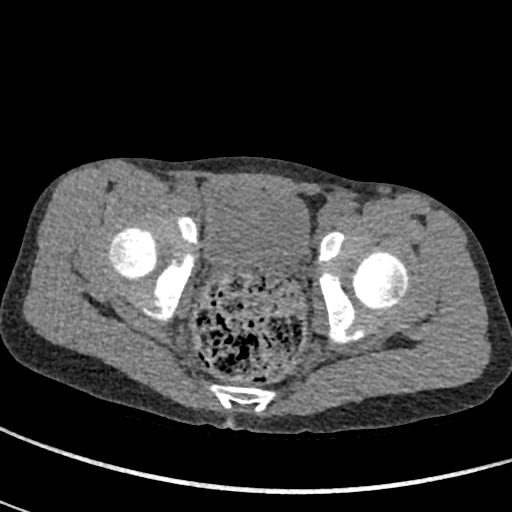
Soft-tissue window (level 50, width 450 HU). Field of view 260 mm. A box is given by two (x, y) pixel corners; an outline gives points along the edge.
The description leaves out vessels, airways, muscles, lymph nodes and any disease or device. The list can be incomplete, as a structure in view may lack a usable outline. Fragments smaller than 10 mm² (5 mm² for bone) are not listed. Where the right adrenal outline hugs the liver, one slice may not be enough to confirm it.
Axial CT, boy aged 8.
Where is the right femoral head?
At (109, 227)-(156, 278).
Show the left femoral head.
Outline (378, 251) (393, 254) (405, 267) (408, 277) (407, 287) (400, 300) (392, 307) (381, 310) (372, 309) (364, 305) (357, 297) (352, 284) (352, 277) (361, 261) (368, 255).
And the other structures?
- Urinary bladder: outline (203, 182) (301, 199) (309, 214) (305, 252) (293, 260) (224, 258) (204, 254) (206, 207) (201, 188)
- Rectum: outline (236, 262) (282, 266) (296, 276) (305, 293) (309, 326) (302, 357) (284, 379) (271, 385) (245, 386) (218, 381) (199, 366) (192, 350) (189, 317) (196, 291) (212, 270)
- Other bones: outline (187, 254) (193, 258) (193, 264) (180, 293) (177, 304) (171, 315) (165, 319) (161, 319) (148, 314) (144, 309) (153, 314) (160, 313) (162, 309) (155, 303) (158, 299) (154, 293) (158, 278) (172, 264) (173, 261) (179, 267); (178, 217)-(196, 242); outline (214, 385) (256, 388) (262, 391) (272, 392) (274, 395) (267, 402) (264, 408) (259, 411) (256, 410) (256, 407) (260, 403) (258, 401) (241, 403) (236, 400) (229, 399) (228, 401) (230, 407) (227, 408) (221, 403) (216, 393) (211, 389) (211, 387); (319, 232)-(344, 260); outline (325, 273) (337, 277) (339, 286) (347, 297) (354, 311) (354, 317) (344, 331) (345, 334) (347, 336) (352, 336) (360, 330) (363, 333) (360, 337) (342, 342) (336, 341) (330, 336) (331, 327) (329, 323) (328, 310) (320, 284) (320, 278)
- Skin surface: outline (227, 156) (286, 160) (356, 180) (405, 186) (431, 196) (454, 211) (481, 245) (501, 300) (510, 313) (510, 379) (480, 404) (442, 417) (380, 429) (281, 435) (190, 425) (103, 401) (35, 373) (1, 346) (1, 288) (16, 259) (32, 208) (50, 183) (77, 166) (108, 158) (195, 160)